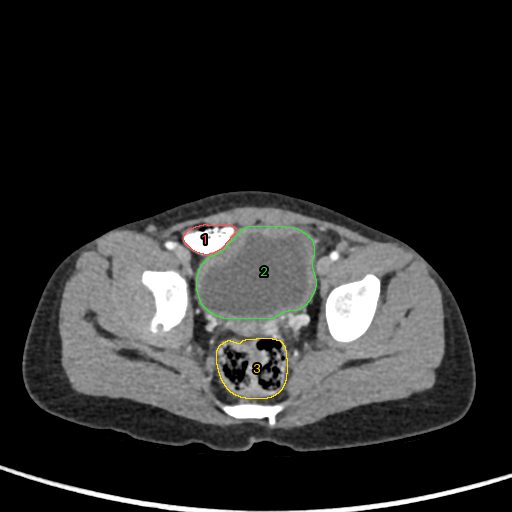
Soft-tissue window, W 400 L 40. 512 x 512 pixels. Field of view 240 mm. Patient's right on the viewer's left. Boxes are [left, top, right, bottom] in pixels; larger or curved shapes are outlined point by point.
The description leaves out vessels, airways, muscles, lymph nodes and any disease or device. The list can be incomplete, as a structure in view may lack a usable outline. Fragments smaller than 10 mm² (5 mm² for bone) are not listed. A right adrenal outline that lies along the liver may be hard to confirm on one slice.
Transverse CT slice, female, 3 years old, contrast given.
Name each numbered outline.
1: large intestine
2: urinary bladder
3: rectum
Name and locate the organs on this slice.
| Label | Position |
|---|---|
| Large intestine | outline 203,224 232,225 236,228 236,231 221,249 213,253 203,254 192,250 183,240 183,235 187,230 |
| Urinary bladder | outline 247,226 294,227 312,239 316,286 306,305 273,318 223,318 212,314 201,304 196,290 201,264 222,250 |
| Rectum | outline 256,338 272,338 283,343 287,358 286,380 282,389 271,397 240,397 230,392 222,382 216,364 216,350 227,340 239,343 245,339 |
| Uterus and cervix | outline 240,319 274,320 276,323 276,330 271,335 245,337 237,334 233,330 226,327 225,325 230,320 |
| Right femoral head | [129, 293, 142, 307] |
| Other bones | outline 145,271 172,271 178,274 185,282 187,304 184,315 178,323 168,330 164,330 161,323 158,323 155,326 155,332 151,329 151,323 157,308 153,292 142,281 142,276; outline 238,405 257,405 272,407 280,406 281,408 274,415 274,422 271,424 270,419 267,416 259,418 234,417 224,409 226,406 233,407; outline 368,274 375,276 379,280 379,294 373,317 361,335 350,341 338,341 330,333 328,327 326,319 327,299 337,287 362,280 |
| Outer skin contour | outline 236,190 277,192 334,210 400,240 441,277 465,323 475,366 473,397 467,410 454,423 430,433 363,449 302,453 274,445 259,445 226,453 204,447 162,447 120,433 84,427 52,415 32,398 22,372 24,346 40,297 54,271 81,246 119,226 206,196 |